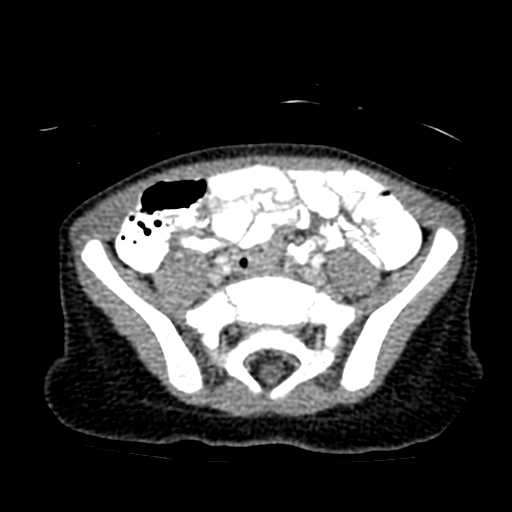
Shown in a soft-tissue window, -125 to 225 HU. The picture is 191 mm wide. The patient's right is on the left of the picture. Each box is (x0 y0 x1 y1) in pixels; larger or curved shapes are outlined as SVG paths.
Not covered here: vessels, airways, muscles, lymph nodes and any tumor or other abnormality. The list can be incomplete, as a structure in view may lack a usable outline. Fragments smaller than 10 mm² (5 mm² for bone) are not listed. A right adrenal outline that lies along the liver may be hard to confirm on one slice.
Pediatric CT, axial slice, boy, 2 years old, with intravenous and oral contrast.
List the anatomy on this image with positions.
[{"structure": "large intestine", "location": ["outline M190 175L206 176L209 181L208 196L201 207L209 217L207 228L178 231L154 272L143 274L135 271L119 258L114 246L124 216L133 209L139 191L148 182L157 178Z", "outline M275 240L281 242L283 246L278 263L275 267L246 274L236 275L231 272L229 266V259L231 256Z"]},
{"structure": "small intestine", "location": ["outline M255 163L306 170L355 169L375 178L394 193L417 221L421 232L419 249L410 260L386 270L378 269L348 245H341L330 252L317 251L304 264L286 268V245L280 238L260 241L236 251L223 250L205 255L173 249L174 237L180 232L207 231L210 228L211 215L206 204L212 188L211 177Z"]},
{"structure": "bones", "location": ["outline M91 240H97L101 244L107 259L125 284L171 322L196 363L201 380V386L198 389L186 392L170 381L164 352L148 323L110 289L82 259V252Z", "outline M247 279L293 280L312 286L317 293H324L335 303L354 310V318L337 336L338 340L330 350L333 354L331 362L322 371L275 398L270 395L272 391L301 366L294 353L274 347H261L250 352L242 365L260 388L255 392L212 361L203 340L204 334L187 323L188 311L201 306L218 292L225 293L227 286Z with a hole M235 319L256 323H300L308 320L322 323L326 327L324 346L310 350L297 338L271 331L253 334L228 350L219 343V332Z", "outline M441 228L454 237L457 243L454 252L390 324L377 353L373 377L363 387L347 389L341 382L344 369L366 322L373 312L401 292L414 278L426 260L436 234Z"]},
{"structure": "skin surface", "location": ["outline M259 141L318 143L343 148L442 190L467 209L475 225L478 249L472 326L480 369L472 391L451 420L434 436L404 449L382 453L331 455L280 446L143 445L98 439L72 429L50 406L44 386L60 342L57 246L64 220L95 193L159 161L207 146Z"]}]